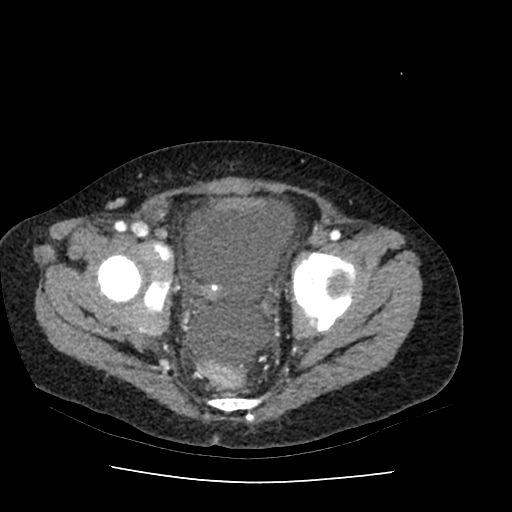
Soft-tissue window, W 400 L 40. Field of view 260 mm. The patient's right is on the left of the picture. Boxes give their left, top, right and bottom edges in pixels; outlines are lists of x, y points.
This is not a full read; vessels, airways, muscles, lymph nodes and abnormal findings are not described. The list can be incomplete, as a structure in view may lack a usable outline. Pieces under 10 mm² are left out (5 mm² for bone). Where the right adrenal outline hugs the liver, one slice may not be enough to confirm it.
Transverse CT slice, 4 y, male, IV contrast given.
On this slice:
The right proximal femur is at outline (113, 255) (120, 255) (129, 259) (135, 266) (140, 277) (141, 284) (138, 291) (126, 301) (113, 301) (108, 298) (100, 289) (98, 283) (97, 274) (101, 263). The urinary bladder is at outline (209, 282) (220, 283) (223, 286) (224, 290) (221, 296) (210, 301) (204, 299) (198, 290) (201, 285); outline (230, 196) (263, 197) (266, 198) (268, 202) (263, 209) (243, 212) (220, 213) (212, 209) (211, 201) (213, 199). The rectum is at outline (210, 359) (226, 362) (245, 370) (249, 376) (249, 381) (245, 388) (235, 392) (220, 392) (209, 387) (202, 379) (200, 366) (203, 362). The other bones are at outline (153, 282) (158, 282) (160, 286) (164, 282) (168, 283) (163, 303) (159, 310) (150, 309) (144, 302) (146, 292); left=155, top=245, right=169, bottom=259; outline (226, 398) (258, 401) (256, 404) (249, 408) (238, 408) (231, 410) (221, 409) (209, 403) (211, 400) (220, 400); left=246, top=415, right=252, bottom=419; outline (313, 253) (335, 256) (353, 267) (353, 277) (338, 268) (327, 278) (325, 289) (332, 299) (349, 294) (351, 301) (325, 330) (318, 329) (318, 319) (306, 314) (297, 302) (294, 293) (295, 271). The skin surface is at outline (209, 140) (265, 142) (323, 158) (381, 191) (432, 237) (455, 274) (463, 320) (459, 360) (439, 392) (383, 420) (312, 443) (275, 449) (236, 450) (181, 445) (151, 437) (117, 419) (60, 399) (35, 382) (22, 358) (1, 300) (1, 233) (59, 204) (138, 156) (173, 145).